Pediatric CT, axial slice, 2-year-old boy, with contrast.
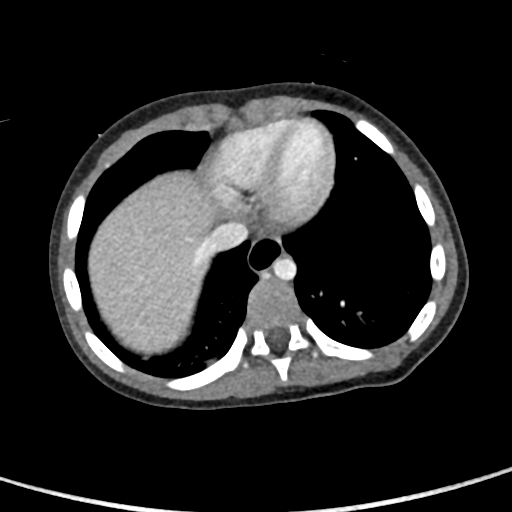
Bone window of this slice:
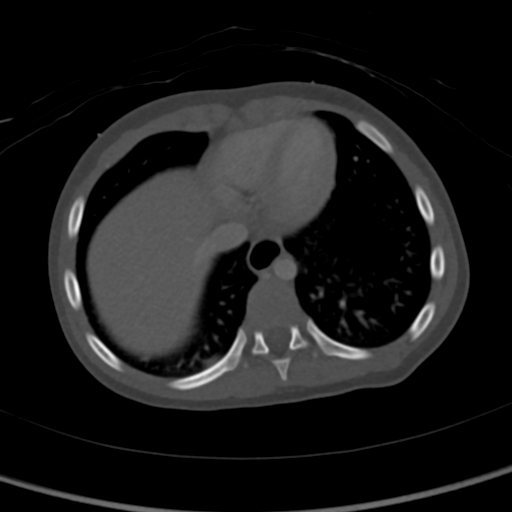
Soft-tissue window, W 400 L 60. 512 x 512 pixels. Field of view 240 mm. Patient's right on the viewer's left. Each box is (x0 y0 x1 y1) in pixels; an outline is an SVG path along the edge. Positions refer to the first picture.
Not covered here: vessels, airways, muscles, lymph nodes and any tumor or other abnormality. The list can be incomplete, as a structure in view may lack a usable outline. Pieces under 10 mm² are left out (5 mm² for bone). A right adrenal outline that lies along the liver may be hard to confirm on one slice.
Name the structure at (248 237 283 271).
Esophagus.
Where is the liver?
Outline M179 171L196 175L203 193L217 213V222L205 240V251L210 261L181 340L163 353L142 354L124 346L104 320L90 280V250L99 226L115 207L154 178Z.
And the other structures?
Spinal canal: (266 327 290 352)
Right lung: outline M174 130L207 134V147L197 163L157 173L133 189L101 220L89 242L87 280L99 321L115 343L147 361L171 354L188 341L195 330L207 276L220 254L247 243V265L257 280L247 294L245 315L227 351L207 359L198 371L165 377L130 365L99 337L84 308L76 274V246L86 201L100 176L142 139Z
Left lung: outline M322 111L346 118L394 162L411 190L429 237L430 283L427 297L398 337L375 347L344 343L316 324L302 308L296 294L295 280L300 265L285 246L287 238L318 217L336 186V139L326 121L316 114Z with a hole M318 286L324 289V295L313 300L309 295H316Z with a hole M356 309L364 311L366 327L353 313Z
Heart: outline M304 116L321 122L333 142V182L320 208L301 225L288 226L241 219L216 207L201 182L204 161L215 144L246 128Z
Bones: (63 269 80 310); (67 196 84 238); outline M87 332L94 335L119 360L123 370L122 371H119L109 366L93 351L86 339Z; outline M241 328L245 333L246 342L241 351L239 361L232 370L226 371L214 380L192 389L181 390L168 385L174 380L199 373L220 360L229 351Z; (252 331 269 354); (272 357 290 380); (289 325 307 350); outline M309 319L322 333L330 339L353 348L365 350L371 355L365 359L359 360H352L333 355H327L323 352L315 339L307 330L306 323Z; outline M361 120L373 126L385 137L392 147L391 152L383 149L357 127L358 122Z; outline M429 302H433L435 304V311L433 317L421 334L413 340L411 338L409 330L423 307Z; (415 186 434 225); (430 245 445 279)
Skin surface: outline M272 82H309L352 94L384 114L409 137L435 171L457 219L469 272L463 306L445 338L408 375L388 385L301 401L227 409H178L127 397L105 385L86 368L68 342L58 317L50 285L48 248L54 214L64 187L90 145L133 110L184 92L239 89Z